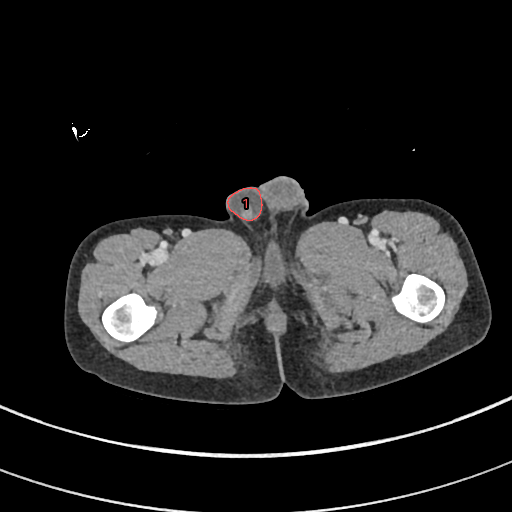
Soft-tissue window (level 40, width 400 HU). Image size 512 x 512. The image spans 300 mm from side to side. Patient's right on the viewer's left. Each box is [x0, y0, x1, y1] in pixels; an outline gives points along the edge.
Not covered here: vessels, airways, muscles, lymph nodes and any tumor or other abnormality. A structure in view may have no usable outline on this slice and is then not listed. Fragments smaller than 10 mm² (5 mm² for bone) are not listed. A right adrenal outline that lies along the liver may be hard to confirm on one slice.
Axial CT image, 7 y, boy, contrast given.
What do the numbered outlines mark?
1: gonad (testis)
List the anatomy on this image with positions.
Gonad (testis): outline 250,187 256,188 259,191 262,205 260,213 256,218 252,220 246,220 239,217 231,211 228,207 227,201 233,193 243,188
Bones: outline 131,293 140,296 147,306 152,306 156,311 156,315 152,325 141,335 131,341 122,341 108,333 102,322 102,314 105,309 116,300; outline 410,274 418,274 426,277 436,283 444,293 443,307 435,317 426,322 413,320 399,312 392,301 392,298 401,291 405,279
Skin surface: outline 274,178 289,178 296,182 314,208 368,198 411,198 432,203 449,213 471,245 489,297 491,317 482,340 443,363 376,389 326,399 309,399 285,391 268,401 248,405 193,403 144,395 111,385 75,362 64,332 64,301 72,258 89,234 105,224 127,218 165,214 216,218 224,212 229,198 236,191